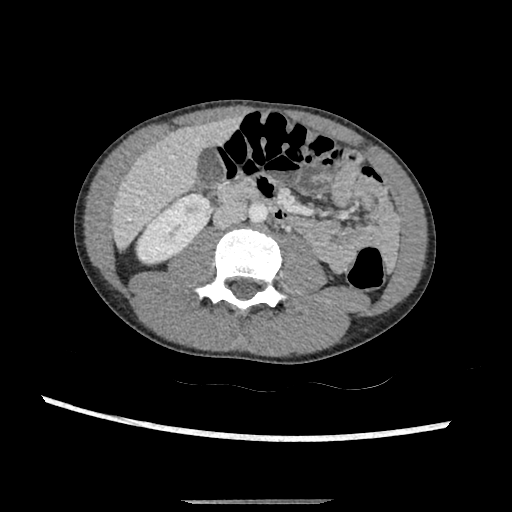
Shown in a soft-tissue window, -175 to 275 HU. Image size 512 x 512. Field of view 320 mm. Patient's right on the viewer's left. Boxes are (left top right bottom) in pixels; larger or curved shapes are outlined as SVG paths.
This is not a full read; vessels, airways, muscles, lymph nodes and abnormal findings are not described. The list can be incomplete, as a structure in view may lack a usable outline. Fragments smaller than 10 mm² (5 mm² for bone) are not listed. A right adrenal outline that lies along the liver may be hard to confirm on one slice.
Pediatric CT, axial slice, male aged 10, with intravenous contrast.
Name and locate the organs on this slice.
[{"structure": "liver", "location": ["outline M238 115L241 116L239 122L221 143L205 145L197 152L191 186L159 209L120 250L112 230V209L118 189L138 157L174 130Z"]},
{"structure": "gallbladder", "location": ["outline M205 147H211L216 151L225 171V177L223 181L220 185L214 188L203 187L196 180V161L199 152Z"]},
{"structure": "duodenum", "location": ["outline M257 173L270 174L275 179L277 186L276 200L290 216L289 220L285 224L277 225L274 223L269 208L266 202L262 199H225L219 195L218 193L220 189L226 182L237 177L251 176Z"]},
{"structure": "small intestine", "location": ["outline M338 146L359 150L389 189L388 197L400 220L397 258L389 275L382 248L376 243L357 247L343 272L335 274L288 224L292 216H300L314 220L336 219L342 227L364 226V213L358 201L340 207L288 186L279 187L272 173L262 171L267 162L280 154L294 163L311 165Z"]},
{"structure": "large intestine", "location": ["outline M194 182L200 187L206 189H215L220 186L218 190V195L223 200V204L219 208L214 209L212 207L210 200L204 194L196 191H189Z", "outline M259 108L277 109L293 120L332 137L337 145L310 164L295 162L280 153L267 161L260 171L224 182L226 169L215 146L227 139L247 112Z", "outline M367 245H376L381 250L384 261L385 281L383 286L378 289L370 291H358L353 289L347 283L345 276L350 264L354 259L356 251L359 248Z"]},
{"structure": "right kidney", "location": ["outline M191 193L204 196L209 202L211 213L205 225L184 248L169 259L154 265H146L139 261L135 253V246L142 232L163 210L179 198Z"]},
{"structure": "bones", "location": ["outline M240 229L262 233L270 237L279 248L281 262L271 280V285L284 297L273 307L260 302L242 309L224 299L215 303L206 295L200 297L196 290L211 284L216 278L215 252L219 241L225 234Z with a hole M238 275L262 279L268 283V286L251 299L239 300L223 284L225 278Z"]},
{"structure": "skin surface", "location": ["outline M217 100L308 106L330 112L373 135L405 164L421 187L431 211L435 257L425 289L397 322L368 341L329 357L304 363H269L200 356L170 349L130 326L100 296L82 266L74 237L76 203L88 173L117 139L138 124L172 110Z"]}]